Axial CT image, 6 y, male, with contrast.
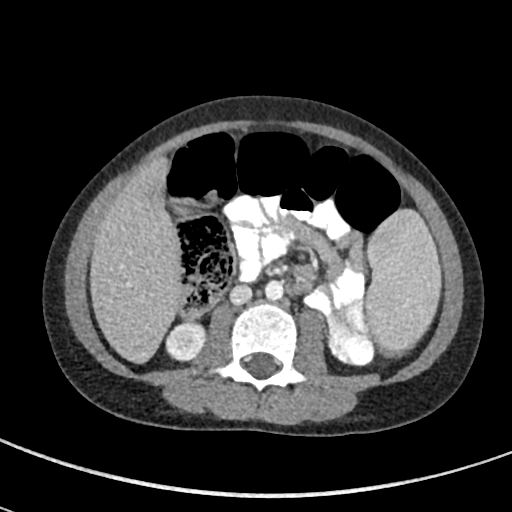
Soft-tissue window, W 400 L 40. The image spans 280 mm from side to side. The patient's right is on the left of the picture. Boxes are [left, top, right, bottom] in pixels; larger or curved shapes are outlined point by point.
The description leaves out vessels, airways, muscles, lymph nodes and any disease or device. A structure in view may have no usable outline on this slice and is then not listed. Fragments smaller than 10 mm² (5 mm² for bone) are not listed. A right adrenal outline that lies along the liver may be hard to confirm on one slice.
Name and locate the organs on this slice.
Liver: outline 158,157 166,160 162,197 171,234 177,306 152,355 137,364 113,348 98,323 90,289 91,259 104,219 134,178. Spleen at outline 404,208 416,211 429,230 438,255 441,286 433,319 422,336 403,353 386,356 374,341 365,315 365,294 372,278 367,245 378,226. Small bowel at outline 326,144 336,145 349,153 347,166 333,190 332,202 343,222 362,236 363,316 374,349 371,360 361,365 345,363 332,354 324,314 303,301 325,274 317,251 295,242 280,258 265,266 254,281 241,282 234,234 223,211 225,205 241,195 270,198 287,190 300,190 313,152. The large bowel is at outline 218,130 235,136 274,130 295,133 305,142 310,153 309,161 299,188 287,188 270,196 248,194 239,188 231,200 221,204 220,211 229,227 235,251 235,277 211,310 197,319 184,320 178,312 173,232 165,209 167,168 173,151 180,144; outline 359,154 366,154 387,170 396,179 400,189 400,201 396,209 368,231 362,231 348,224 334,202 335,191 350,161. Right kidney at outline 187,322 198,324 205,332 205,339 201,347 193,357 187,360 180,360 171,356 168,353 166,348 166,339 177,325. Bone: outline 266,304 275,306 291,317 295,328 295,347 291,367 304,378 300,381 288,382 284,386 266,384 258,389 251,382 236,381 230,375 224,376 217,370 226,367 234,360 232,337 238,318 250,308 with a hole 252,351 266,351 273,354 283,362 282,370 266,380 256,380 238,363 241,356. Body surface (skin): outline 240,95 305,98 363,118 410,150 435,176 457,207 471,235 481,267 483,324 475,357 462,383 448,400 425,417 387,431 335,437 245,430 174,431 133,423 107,413 86,399 60,368 44,322 42,284 52,240 71,203 112,157 154,125 192,106.